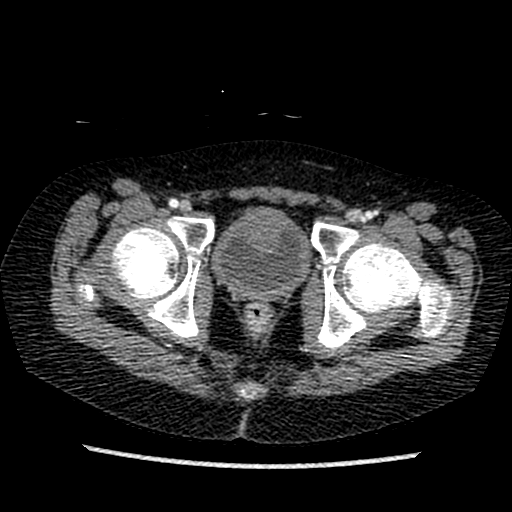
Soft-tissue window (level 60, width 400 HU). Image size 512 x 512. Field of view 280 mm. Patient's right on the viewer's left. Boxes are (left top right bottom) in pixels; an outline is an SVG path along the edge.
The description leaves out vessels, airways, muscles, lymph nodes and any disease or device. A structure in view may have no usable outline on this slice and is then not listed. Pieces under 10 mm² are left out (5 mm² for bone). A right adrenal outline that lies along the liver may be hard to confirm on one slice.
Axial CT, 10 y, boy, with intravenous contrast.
Outlined structures:
| Structure | Location |
|---|---|
| Right femoral head | (82 284 93 299); outline M142 228L157 230L165 234L178 254L177 276L174 284L166 292L148 298L136 297L126 291L118 282L112 263L114 250L119 241L127 233Z; 11.5 cm² |
| Urinary bladder | outline M264 208L284 213L304 233L309 247V270L304 281L287 295L270 299L241 297L218 280L212 267V256L219 239L235 221Z; 21.0 cm² |
| Rectum | outline M251 301L266 302L270 305L272 309V316L268 328L262 339L258 342H254L251 339L243 316L244 305Z; 2.8 cm² |
| Left proximal femur | outline M372 244L398 251L422 280L437 281L448 288L451 300L447 319L438 332L430 336L419 334L422 304L418 300L378 312L363 311L349 301L343 286L346 262L356 251Z; 16.8 cm² |
| Other bones | outline M189 255L199 261L198 274L192 298L194 319L198 331L195 335L183 337L176 333H172L173 331L170 328L148 314L150 311L153 312L155 310L154 304L169 296L182 283L188 272L187 258Z; outline M178 216L210 219L212 221L214 226L213 237L199 253L194 250H187L180 238L172 231L168 225V223L172 221L173 217Z; outline M317 222L336 225L343 228H349L355 230L358 234L355 242L348 248L345 253L340 256V259L337 263H324L322 261L321 253L312 244L311 235L313 227Z; outline M330 265L335 266L333 273V286L335 290L345 303L365 321V326L363 328L354 332L347 341L333 349L321 344L318 338L323 324L326 307L324 303L323 271L324 268Z |
| Skin surface | outline M243 140H284L308 144L396 172L451 184L481 198L510 223V299L489 359L467 395L420 419L352 439L305 447H263L243 441H188L138 429L58 393L30 372L16 344L1 298L0 261L1 253L36 196L60 175L91 162L153 156Z |